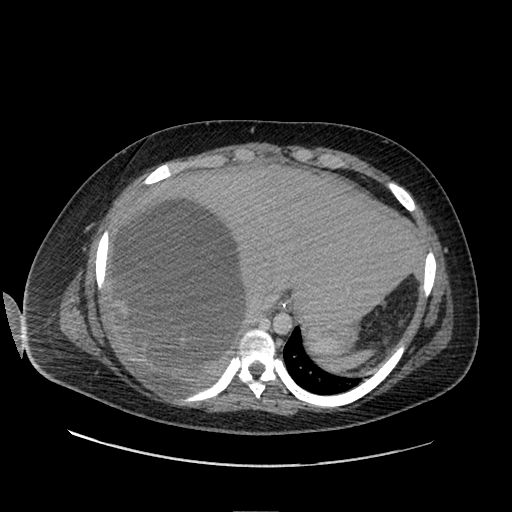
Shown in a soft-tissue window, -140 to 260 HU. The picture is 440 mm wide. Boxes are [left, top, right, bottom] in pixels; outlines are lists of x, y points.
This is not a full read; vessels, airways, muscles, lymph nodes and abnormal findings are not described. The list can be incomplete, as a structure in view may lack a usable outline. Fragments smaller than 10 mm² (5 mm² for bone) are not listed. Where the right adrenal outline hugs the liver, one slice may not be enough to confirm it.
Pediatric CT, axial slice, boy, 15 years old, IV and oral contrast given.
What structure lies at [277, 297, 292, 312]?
Esophagus.
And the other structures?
Liver: outline 264,163 294,166 317,174 405,226 421,245 421,279 418,281 412,272 408,273 364,316 345,327 320,335 311,333 300,320 292,294 285,289 241,333 223,371 211,385 192,394 162,391 131,365 110,324 106,270 112,232 134,201 163,180 186,172 228,170
Spinal canal: [249, 362, 263, 374]
Left lung: outline 295,328 298,328 303,349 313,363 330,374 354,379 356,383 344,391 329,394 315,393 300,386 288,372 283,355 284,346
Stomach: outline 356,324 360,325 359,331 351,348 346,353 333,356 320,356 311,353 307,349 305,342 306,338 312,341 326,340 343,333
Spleen: outline 372,348 373,352 366,360 354,367 344,370 331,369 318,361 334,359
Bones: [95, 232, 108, 286]; outline 164,165 167,166 170,174 167,177 153,183 145,182 151,173; outline 255,330 261,330 269,336 273,343 273,359 282,363 294,383 306,392 317,396 335,396 355,389 372,377 400,348 403,350 395,365 377,385 357,399 342,405 321,406 299,399 282,381 275,368 273,369 274,379 266,381 260,379 265,371 265,365 259,360 254,360 248,366 250,380 241,379 240,366 229,383 214,396 189,401 189,398 212,387 232,359 242,360 241,341 247,333; outline 253,382 260,383 264,386 259,397 256,397 256,395 250,388 249,385; outline 390,184 396,185 408,194 414,204 414,208 412,210 409,210 400,202 390,188; [423, 253, 436, 295]
Skin surface: outline 208,120 329,122 354,126 398,143 431,171 447,195 463,230 479,301 475,355 466,374 455,386 438,397 395,415 347,429 292,435 229,435 165,425 131,415 59,385 35,369 16,344 6,301 22,296 34,257 64,206 89,176 130,144 165,128